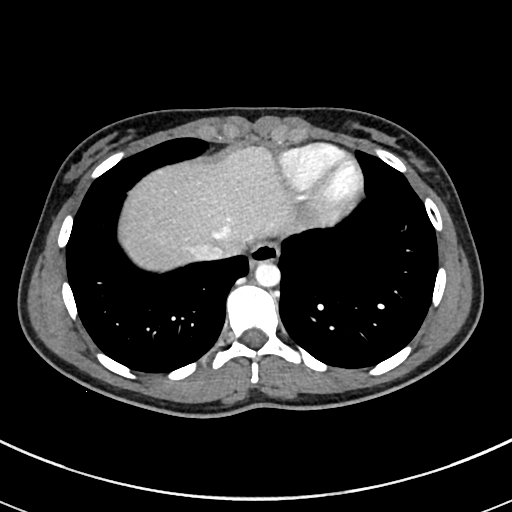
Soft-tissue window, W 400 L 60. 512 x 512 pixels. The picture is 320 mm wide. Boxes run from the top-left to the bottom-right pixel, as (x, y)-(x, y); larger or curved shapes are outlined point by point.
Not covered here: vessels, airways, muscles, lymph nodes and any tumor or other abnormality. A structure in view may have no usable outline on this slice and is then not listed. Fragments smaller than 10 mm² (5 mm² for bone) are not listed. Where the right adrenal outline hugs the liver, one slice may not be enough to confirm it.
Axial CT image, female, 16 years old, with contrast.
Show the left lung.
Outline (357, 152) (378, 158) (401, 173) (421, 201) (435, 233) (437, 271) (425, 316) (408, 342) (372, 365) (342, 367) (317, 359) (289, 334) (280, 316) (282, 272) (278, 263) (285, 240) (335, 228) (367, 197); area 87.6 cm².
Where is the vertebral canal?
At (242, 329)-(267, 349).
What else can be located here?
Right breast: outline (122, 129) (131, 129) (135, 133) (134, 137) (128, 142) (104, 155) (72, 183) (64, 183) (63, 180) (66, 172) (79, 155) (89, 145) (106, 134); area 5.3 cm²
Right lung: outline (179, 138) (195, 138) (203, 141) (206, 147) (197, 155) (151, 169) (125, 192) (115, 220) (113, 236) (116, 245) (134, 268) (147, 274) (159, 276) (191, 264) (227, 258) (246, 264) (247, 272) (229, 288) (225, 296) (223, 323) (213, 344) (204, 353) (194, 361) (168, 371) (142, 371) (106, 354) (88, 332) (70, 286) (66, 247) (74, 219) (97, 178) (131, 156); area 77.4 cm²
Liver: outline (250, 147) (263, 147) (271, 153) (279, 176) (295, 198) (297, 215) (311, 227) (282, 239) (255, 237) (243, 252) (232, 256) (227, 256) (215, 244) (190, 244) (187, 247) (191, 256) (188, 261) (162, 271) (145, 269) (131, 259) (120, 243) (117, 229) (128, 196) (145, 176) (185, 161) (221, 160); area 59.8 cm²
Esophagus: (248, 241)-(279, 262); area 2.1 cm²
Heart: outline (311, 143) (327, 143) (347, 150) (354, 157) (363, 181) (364, 192) (360, 201) (340, 221) (327, 227) (311, 225) (302, 219) (295, 194) (282, 177) (277, 162) (281, 154); area 20.8 cm²
Left breast: outline (349, 119) (377, 128) (402, 141) (427, 160) (437, 170) (440, 178) (432, 177) (417, 170) (410, 160) (399, 151) (368, 137) (346, 131) (343, 128) (343, 123); area 5.2 cm²
Bone: (58, 216)-(72, 246); outline (64, 283) (66, 283) (69, 286) (75, 303) (76, 314) (74, 318) (70, 315) (63, 301) (62, 286); outline (119, 153) (121, 153) (122, 155) (115, 164) (101, 174) (95, 177) (92, 176) (94, 170) (103, 161) (110, 156); outline (98, 354) (102, 354) (126, 367) (134, 377) (126, 377) (108, 369) (98, 359); outline (193, 363) (195, 364) (195, 369) (184, 378) (174, 380) (169, 377) (169, 375) (173, 371); outline (246, 285) (264, 290) (274, 300) (278, 320) (275, 335) (283, 344) (299, 355) (298, 363) (288, 361) (276, 354) (258, 355) (257, 353) (254, 357) (243, 355) (231, 357) (217, 368) (212, 366) (218, 352) (228, 350) (235, 341) (256, 353) (269, 339) (263, 330) (255, 326) (245, 329) (236, 336) (230, 325) (228, 298) (234, 290); (251, 362)-(258, 382); outline (300, 348) (324, 364) (326, 368) (323, 371) (318, 371) (308, 367) (304, 363); outline (406, 347) (410, 349) (409, 353) (405, 359) (395, 367) (381, 374) (375, 375) (370, 373) (370, 371) (378, 364) (390, 358); outline (377, 150) (382, 150) (395, 156) (404, 165) (405, 170) (401, 171) (384, 161) (378, 155) (376, 151); outline (427, 198) (435, 204) (440, 213) (442, 227) (439, 230) (433, 225) (426, 210) (425, 201); (433, 268)-(446, 305)
Body surface (skin): outline (232, 106) (322, 106) (358, 110) (401, 126) (429, 149) (447, 172) (457, 192) (475, 244) (483, 281) (483, 302) (477, 324) (449, 359) (413, 383) (358, 403) (308, 410) (263, 407) (221, 417) (197, 418) (160, 413) (98, 393) (58, 371) (34, 349) (20, 324) (18, 287) (48, 192) (68, 155) (94, 132) (137, 114) (176, 108)